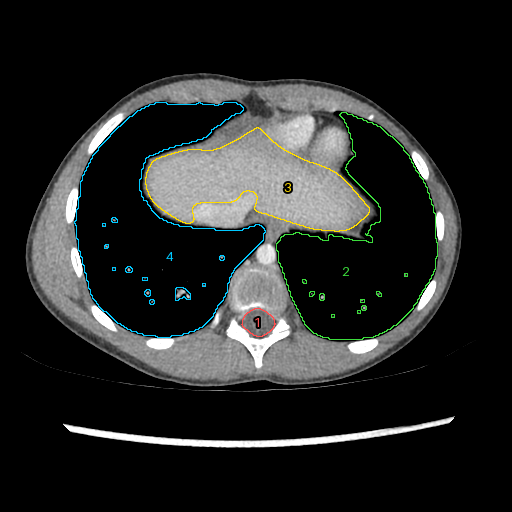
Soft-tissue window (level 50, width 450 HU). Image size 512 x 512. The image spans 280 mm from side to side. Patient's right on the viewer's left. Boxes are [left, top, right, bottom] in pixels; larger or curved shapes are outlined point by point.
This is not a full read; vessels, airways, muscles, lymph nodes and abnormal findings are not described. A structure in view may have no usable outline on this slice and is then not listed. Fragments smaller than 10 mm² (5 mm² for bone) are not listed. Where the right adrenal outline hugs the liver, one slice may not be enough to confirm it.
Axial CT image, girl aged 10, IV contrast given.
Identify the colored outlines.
1: spinal canal
2: left lung
3: liver
4: right lung
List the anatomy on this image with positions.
| Structure | Location |
|---|---|
| Right lung | outline 155,102 215,105 236,102 243,110 212,129 206,137 164,149 145,159 139,189 151,209 160,218 180,226 241,230 259,224 265,230 263,240 234,269 227,292 213,316 194,331 170,337 131,331 98,306 88,288 74,223 80,181 92,155 129,116 with a hole 177,287 184,288 190,298 183,296 176,300; 73.9 cm² |
| Liver | outline 256,127 285,150 340,175 369,207 368,214 346,230 313,229 256,211 257,197 247,190 231,202 197,203 192,208 193,221 185,223 152,201 145,177 153,160 187,149 219,148; 39.9 cm² |
| Spinal canal | outline 254,308 260,308 266,311 274,319 275,324 273,328 262,336 253,335 241,324 244,315 |
| Heart | outline 300,113 310,113 319,131 336,125 346,132 346,154 337,169 291,151 278,143 264,129 264,126 269,122; 8.5 cm² |
| Esophagus | [266, 222, 283, 241] |
| Left lung | outline 341,112 380,126 403,147 427,187 435,213 437,256 429,282 413,308 396,325 362,339 329,339 313,333 304,324 290,296 276,250 281,236 295,232 323,240 332,234 372,241 365,233 371,224 380,220 380,208 345,169 355,153 348,128 339,115; 59.8 cm² |
| Bones | [65, 188, 77, 222]; [70, 248, 82, 276]; outline 120,113 122,115 121,120 95,149 89,153 89,145 97,132 110,119; [91, 306, 116, 331]; [146, 338, 173, 349]; outline 281,319 289,326 289,333 285,337 274,342 265,350 262,356 262,364 260,367 256,367 254,358 250,351 241,342 229,337 227,334 227,329 231,321 235,320 237,324 243,328 250,337 256,339 266,338; [236, 302, 263, 310]; [348, 339, 377, 353]; [412, 152, 428, 178]; [418, 281, 436, 309]; [436, 212, 444, 239] |
| Skin surface | outline 192,73 220,74 246,80 316,80 342,86 369,99 388,114 439,170 451,190 459,214 460,243 455,269 435,313 412,339 392,355 365,371 323,383 184,385 151,377 102,351 68,329 39,299 28,275 26,244 38,204 62,160 82,135 128,94 162,78 |